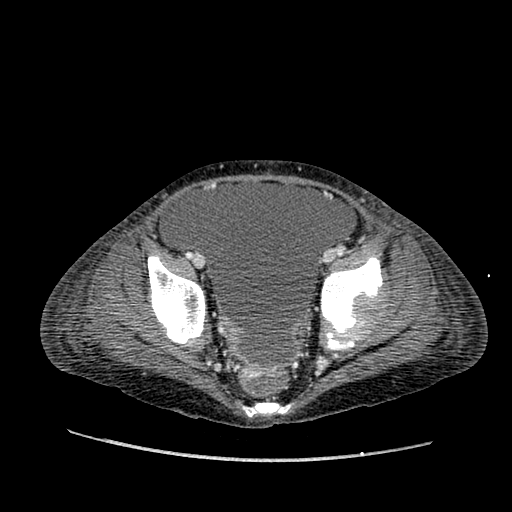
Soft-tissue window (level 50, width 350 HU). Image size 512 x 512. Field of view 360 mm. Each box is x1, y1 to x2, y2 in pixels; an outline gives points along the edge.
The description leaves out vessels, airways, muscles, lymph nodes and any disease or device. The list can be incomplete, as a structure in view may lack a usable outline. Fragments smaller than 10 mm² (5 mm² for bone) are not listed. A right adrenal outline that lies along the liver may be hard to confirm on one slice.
CT, axial slice, male, 12 years old.
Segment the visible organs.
Rectum at outline [248, 366, 271, 366, 282, 368, 287, 373, 287, 383, 280, 392, 273, 396, 259, 397, 251, 395, 243, 390, 239, 380, 240, 371]. The bones are at outline [150, 256, 159, 258, 166, 269, 195, 283, 202, 291, 204, 297, 203, 328, 198, 336, 189, 338, 184, 343, 176, 342, 168, 337, 167, 329, 158, 320, 152, 306, 148, 269]; outline [266, 402, 276, 403, 281, 408, 285, 408, 288, 405, 289, 407, 283, 413, 278, 412, 277, 410, 274, 412, 260, 413, 257, 410, 250, 416, 246, 413, 244, 409, 245, 407, 248, 409, 254, 409, 257, 404]; outline [371, 257, 374, 257, 379, 262, 382, 284, 377, 287, 375, 294, 368, 295, 362, 291, 352, 298, 350, 316, 356, 321, 350, 328, 339, 332, 332, 322, 322, 314, 321, 298, 324, 282, 331, 274, 356, 269, 365, 264]; x1=328 y1=339 x2=341 y2=349. The skin surface is at outline [229, 160, 287, 160, 324, 168, 369, 191, 422, 228, 456, 264, 481, 302, 487, 323, 487, 342, 479, 359, 455, 375, 390, 401, 262, 429, 233, 427, 186, 417, 55, 366, 42, 346, 40, 322, 46, 301, 64, 273, 102, 235, 162, 188, 192, 170].